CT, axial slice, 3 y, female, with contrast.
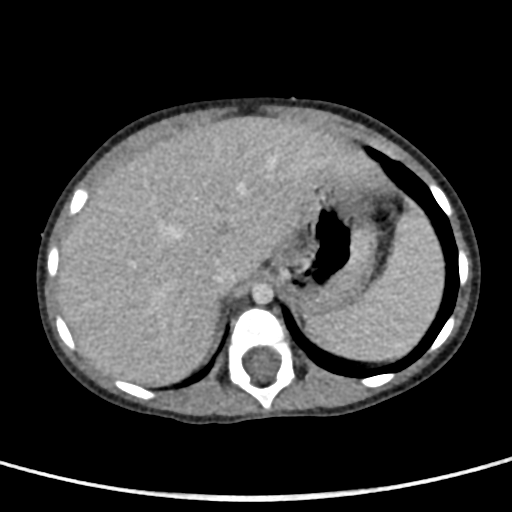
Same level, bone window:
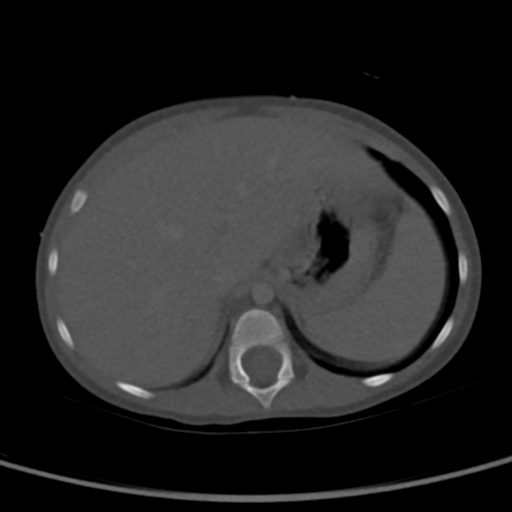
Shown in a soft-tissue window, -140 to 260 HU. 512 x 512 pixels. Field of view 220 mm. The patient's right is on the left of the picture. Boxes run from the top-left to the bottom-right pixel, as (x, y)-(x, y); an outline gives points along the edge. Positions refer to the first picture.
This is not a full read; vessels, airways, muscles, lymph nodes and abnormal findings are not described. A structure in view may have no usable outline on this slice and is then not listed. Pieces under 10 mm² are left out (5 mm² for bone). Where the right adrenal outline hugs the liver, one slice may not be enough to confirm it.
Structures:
Spinal canal: outline (255, 349) (269, 350) (277, 358) (277, 367) (274, 373) (266, 379) (258, 379) (254, 377) (249, 373) (246, 368) (246, 357) (251, 351)
Left lung: outline (371, 151) (404, 166) (430, 191) (451, 228) (457, 250) (459, 281) (455, 303) (450, 314) (429, 346) (416, 359) (398, 370) (366, 375) (344, 374) (318, 364) (314, 359) (321, 358) (322, 354) (311, 348) (304, 348) (296, 340) (287, 317) (293, 321) (299, 333) (316, 350) (330, 356) (330, 361) (336, 366) (366, 372) (378, 371) (407, 358) (421, 344) (442, 310) (448, 286) (448, 262) (432, 218) (388, 174) (382, 162) (373, 156); 7.3 cm²
Liver: outline (246, 117) (290, 122) (329, 134) (370, 162) (389, 189) (380, 191) (330, 174) (314, 175) (308, 183) (306, 204) (291, 233) (254, 272) (220, 298) (211, 345) (190, 372) (175, 381) (154, 385) (119, 378) (103, 371) (80, 349) (59, 301) (62, 253) (74, 224) (100, 185) (140, 154) (188, 130); 87.5 cm²
Spleen: outline (407, 203) (422, 212) (441, 254) (442, 285) (434, 313) (416, 343) (396, 359) (370, 361) (338, 355) (310, 335) (305, 318) (351, 306) (368, 292) (384, 269) (398, 221); 19.8 cm²
Stomach: outline (319, 175) (343, 180) (357, 191) (375, 233) (376, 244) (371, 271) (363, 287) (340, 305) (309, 313) (296, 304) (279, 269) (286, 258) (304, 251) (310, 243) (310, 183); 15.9 cm²
Large intestine: outline (377, 193) (385, 194) (388, 196) (395, 206) (395, 210) (392, 217) (382, 224) (376, 223) (370, 214) (370, 200) (372, 196); 1.2 cm²
Bones: (48, 248)-(58, 275); (57, 318)-(74, 348); (70, 190)-(87, 213); (116, 381)-(153, 398); outline (252, 309) (269, 312) (279, 323) (283, 333) (282, 341) (287, 345) (290, 353) (294, 375) (290, 382) (273, 397) (269, 407) (265, 407) (256, 397) (231, 378) (230, 347) (232, 335) (239, 318) with a hole (258, 344) (271, 345) (282, 356) (282, 364) (276, 382) (263, 389) (254, 387) (249, 383) (250, 378) (241, 363) (244, 352); (363, 374)-(393, 387); (431, 185)-(450, 214); (432, 318)-(453, 349); (459, 251)-(468, 283)
Skin surface: outline (234, 96) (291, 96) (354, 108) (397, 132) (445, 178) (465, 212) (475, 239) (479, 257) (479, 290) (465, 337) (453, 355) (431, 375) (384, 401) (345, 415) (275, 417) (229, 425) (194, 425) (111, 403) (87, 389) (61, 363) (46, 335) (37, 295) (40, 242) (59, 196) (79, 168) (113, 134) (131, 122) (170, 106)